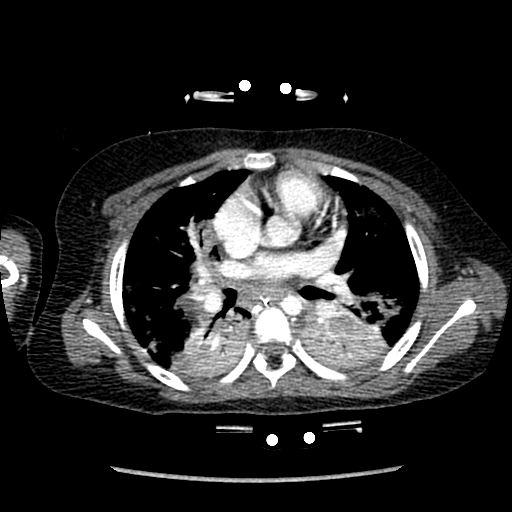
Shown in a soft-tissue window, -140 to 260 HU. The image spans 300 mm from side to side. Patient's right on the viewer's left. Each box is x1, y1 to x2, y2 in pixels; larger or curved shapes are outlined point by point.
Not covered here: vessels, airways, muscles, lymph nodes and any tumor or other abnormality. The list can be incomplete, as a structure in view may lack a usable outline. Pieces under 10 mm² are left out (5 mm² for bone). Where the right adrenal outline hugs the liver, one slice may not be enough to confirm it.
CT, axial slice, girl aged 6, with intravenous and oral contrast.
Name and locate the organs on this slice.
Vertebral canal: x1=263 y1=342 x2=283 y2=364
Right lung: outline [239, 169, 247, 171, 246, 177, 215, 213, 210, 218, 191, 220, 185, 228, 194, 259, 189, 267, 187, 289, 175, 305, 183, 312, 187, 329, 181, 346, 173, 350, 167, 364, 162, 365, 152, 357, 156, 344, 141, 345, 125, 315, 123, 277, 131, 237, 146, 211, 169, 190, 194, 184, 223, 170]
Left lung: outline [328, 176, 367, 187, 382, 198, 401, 221, 417, 272, 419, 294, 408, 326, 392, 344, 382, 334, 382, 322, 371, 321, 365, 306, 367, 302, 374, 302, 385, 316, 389, 312, 385, 301, 373, 293, 354, 293, 348, 285, 348, 275, 335, 270, 348, 232, 348, 221, 341, 198, 326, 181]
Heart: outline [275, 166, 294, 166, 317, 176, 337, 193, 347, 215, 347, 232, 336, 261, 320, 275, 285, 285, 257, 281, 235, 268, 222, 251, 213, 224, 220, 207, 243, 181, 256, 172]
Esophagus: x1=259 y1=292 x2=274 y2=307
Bone: x1=0 y1=255 x2=18 y2=287; outline [85, 319, 88, 319, 95, 323, 119, 349, 119, 352, 115, 352, 106, 343, 90, 334, 84, 328, 83, 321]; outline [123, 245, 125, 245, 125, 249, 123, 253, 123, 269, 121, 276, 121, 323, 116, 317, 112, 307, 109, 293, 109, 281, 114, 256]; outline [150, 366, 157, 366, 171, 372, 186, 387, 186, 389, 177, 389, 164, 383, 150, 371]; x1=182 y1=178 x2=192 y2=185; outline [246, 344, 249, 344, 254, 351, 245, 368, 231, 381, 223, 381, 223, 379, 237, 366, 244, 356]; x1=245 y1=152 x2=275 y2=167; outline [258, 354, 264, 357, 266, 362, 265, 368, 268, 371, 276, 371, 283, 366, 282, 356, 284, 354, 290, 354, 293, 356, 295, 362, 291, 368, 276, 380, 273, 386, 271, 381, 256, 368, 253, 361]; x1=256 y1=308 x2=291 y2=343; outline [296, 341, 299, 342, 303, 350, 314, 361, 326, 368, 341, 374, 342, 377, 340, 379, 323, 377, 307, 366, 294, 351, 293, 346]; x1=331 y1=167 x2=355 y2=180; outline [416, 323, 419, 324, 419, 329, 415, 339, 409, 348, 393, 365, 387, 369, 383, 369, 382, 366, 388, 353, 407, 331]; outline [468, 299, 470, 299, 475, 304, 474, 310, 469, 314, 461, 316, 452, 324, 449, 325, 415, 363, 411, 370, 406, 371, 405, 369, 407, 365, 419, 354, 437, 331, 453, 317, 460, 306]; outline [408, 226, 412, 227, 415, 231, 421, 242, 425, 254, 428, 276, 427, 283, 425, 286, 420, 279, 414, 256, 410, 247, 410, 243, 408, 240, 406, 230]
Body surface (skin): outline [196, 127, 252, 130, 358, 128, 401, 140, 431, 160, 511, 250, 510, 299, 482, 371, 461, 387, 431, 399, 394, 407, 311, 415, 154, 415, 69, 397, 44, 385, 17, 345, 5, 295, 1, 291, 1, 220, 10, 216, 23, 218, 37, 228, 42, 238, 42, 277, 31, 322, 34, 325, 46, 305, 59, 262, 59, 243, 54, 233, 56, 209, 76, 171, 102, 149, 126, 138]